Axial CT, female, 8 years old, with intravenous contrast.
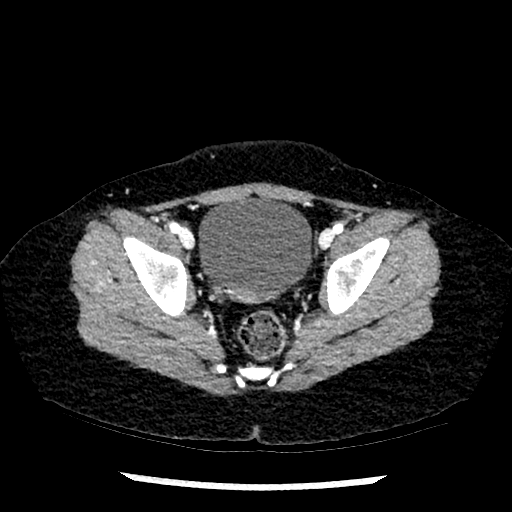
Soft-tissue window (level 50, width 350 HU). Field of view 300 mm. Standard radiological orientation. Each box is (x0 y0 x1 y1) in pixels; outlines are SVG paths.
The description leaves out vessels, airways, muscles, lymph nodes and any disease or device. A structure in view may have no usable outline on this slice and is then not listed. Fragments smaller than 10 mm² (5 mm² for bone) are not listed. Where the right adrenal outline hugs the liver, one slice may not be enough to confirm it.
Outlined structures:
| Label | Position |
|---|---|
| Urinary bladder | outline M247 198L286 204L307 220L312 238L309 266L305 275L294 284L276 290H254L221 283L202 270L198 247L202 217L217 206Z; 30.6 cm² |
| Uterus and cervix | (222 286 281 304); 2.4 cm² |
| Rectum | (237 309 287 360); 6.9 cm² |
| Bones | outline M127 237H133L159 252L177 258L181 262L186 273V300L183 309L177 315H171L163 311L145 290L123 246V242Z; (236 377 244 386); (240 367 271 379); (268 373 277 385); outline M378 238H385L389 242L378 268L357 299L347 309L335 314L329 308L327 301V273L331 265L337 259L358 250Z |
| Skin surface | outline M254 139H288L319 146L379 178L423 194L510 243V297L487 363L465 398L429 419L389 431L332 443L271 446L181 441L137 433L64 409L42 394L22 358L1 297V257L33 227L108 182L198 148Z |